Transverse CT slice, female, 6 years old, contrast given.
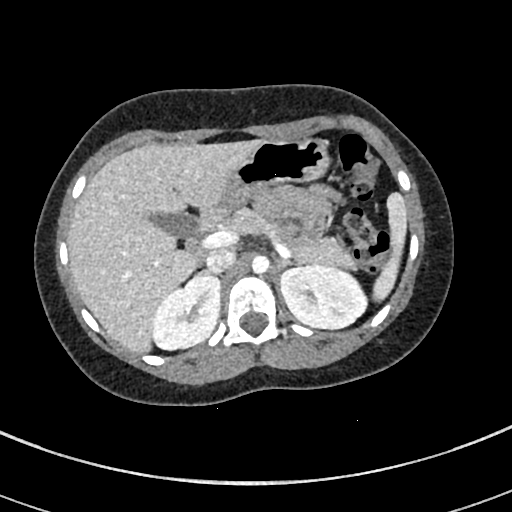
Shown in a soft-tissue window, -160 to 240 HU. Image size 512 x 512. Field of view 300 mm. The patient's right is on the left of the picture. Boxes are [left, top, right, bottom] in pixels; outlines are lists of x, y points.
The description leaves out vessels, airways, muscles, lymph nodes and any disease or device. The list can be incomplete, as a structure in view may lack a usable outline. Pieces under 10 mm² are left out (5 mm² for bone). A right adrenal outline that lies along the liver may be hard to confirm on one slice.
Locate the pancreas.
At [230, 207, 269, 234]; outline 328,236 331,237 347,253 356,265 356,270 347,269 326,263 298,261 293,257 291,250 305,246 312,246.
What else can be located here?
- Spinal canal: [240, 311, 266, 334]
- Liver: outline 255,139 261,140 232,168 216,203 188,205 181,210 153,208 147,213 149,223 174,238 176,248 189,252 196,264 157,304 150,324 149,352 142,355 130,352 99,323 82,299 74,280 68,237 79,197 105,163 134,148
- Gallbladder: [149, 210, 201, 239]
- Spleen: outline 393,192 400,193 405,202 407,229 402,258 395,283 388,295 380,303 376,303 371,298 371,291 392,251 392,231 387,199
- Stomach: outline 308,138 318,139 327,147 328,164 320,178 307,182 278,182 264,185 254,191 247,202 236,210 231,211 217,205 233,171 262,143
- Duodenum: outline 205,207 218,207 228,211 230,213 228,217 230,228 214,231 201,239 200,243 207,252 207,255 204,265 198,267 196,257 192,252 184,247 184,242 188,239 196,237 201,233 203,223 200,217 200,209
- Small intestine: outline 315,182 336,189 346,199 346,204 342,206 333,202 332,211 325,221 321,237 312,244 287,247 283,243 271,241 269,238 271,226 253,208 252,196 268,186 293,184 308,187
- Large intestine: [337, 132, 383, 202]; [342, 206, 390, 274]
- Left adrenal gland: outline 270,251 273,251 283,259 293,261 302,265 287,266 281,273 279,273 276,267 275,260 269,252
- Right kidney: outline 199,275 212,275 219,279 220,310 213,330 207,338 190,347 172,350 159,348 152,338 153,321 159,305 172,292 182,289 189,280
- Left kidney: outline 312,264 339,268 358,281 368,305 353,323 339,329 319,329 304,324 290,311 282,294 281,275 289,268
- Bones: [60, 243, 67, 263]; [72, 176, 85, 197]; [82, 310, 98, 331]; [143, 355, 163, 365]; [208, 323, 225, 346]; outline 244,278 256,278 264,282 269,288 274,300 274,326 277,334 275,337 257,344 251,341 244,341 232,342 226,345 224,338 230,331 227,322 230,292 234,285 with a hole 250,301 253,304 253,308 256,311 266,313 269,320 269,324 256,338 246,333 239,326 238,322 240,316 249,309 246,304; [292, 324, 312, 336]; [371, 305, 389, 326]; [398, 171, 409, 189]; [410, 235, 418, 258]
- Skin surface: outline 273,84 317,84 355,94 390,120 429,162 443,188 453,228 451,280 437,318 421,341 391,366 330,387 266,389 219,403 187,406 139,403 110,393 87,377 64,349 48,321 36,284 36,228 56,176 83,135 104,114 131,98 178,88 245,88